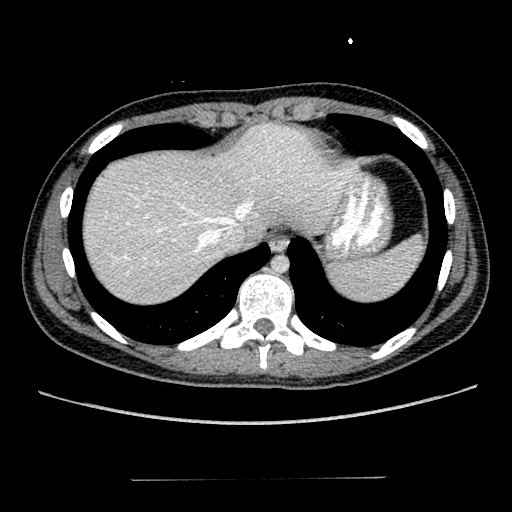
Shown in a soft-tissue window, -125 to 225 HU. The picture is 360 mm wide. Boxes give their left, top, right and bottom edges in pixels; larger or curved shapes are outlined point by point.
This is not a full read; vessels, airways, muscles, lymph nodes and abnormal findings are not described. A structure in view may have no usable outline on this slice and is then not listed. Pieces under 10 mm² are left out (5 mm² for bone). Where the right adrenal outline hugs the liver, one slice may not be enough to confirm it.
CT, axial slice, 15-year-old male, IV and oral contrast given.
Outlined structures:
Vertebral canal: left=254, top=318, right=274, bottom=334
Right lung: outline (158, 124) (193, 128) (207, 138) (195, 147) (160, 147) (128, 153) (111, 159) (97, 173) (83, 203) (80, 233) (85, 260) (99, 285) (117, 300) (131, 306) (159, 306) (187, 292) (223, 260) (263, 245) (269, 249) (267, 260) (243, 279) (233, 304) (218, 321) (173, 343) (140, 341) (104, 318) (80, 286) (68, 239) (68, 218) (74, 192) (91, 158) (124, 133)
Left lung: outline (331, 114) (359, 116) (396, 128) (425, 155) (441, 188) (447, 235) (431, 297) (406, 327) (372, 345) (333, 341) (303, 322) (296, 309) (288, 247) (294, 241) (307, 244) (327, 285) (341, 299) (353, 304) (378, 304) (404, 289) (426, 257) (430, 243) (428, 201) (418, 177) (402, 158) (388, 150) (360, 153) (328, 120)
Esophagus: left=269, top=237, right=286, bottom=252
Liver: outline (263, 123) (293, 126) (307, 135) (334, 166) (350, 160) (361, 168) (347, 180) (323, 231) (309, 235) (287, 226) (271, 227) (258, 244) (222, 257) (183, 292) (159, 303) (128, 303) (105, 289) (90, 267) (82, 240) (84, 209) (100, 172) (126, 156) (160, 150) (204, 157) (220, 156) (229, 152) (250, 129)
Spleen: outline (418, 233) (423, 238) (421, 257) (409, 279) (389, 297) (372, 303) (352, 301) (339, 295) (330, 286) (323, 267) (325, 264) (377, 256)
Stomach: outline (362, 172) (377, 177) (387, 190) (392, 213) (389, 240) (381, 251) (372, 255) (327, 260) (320, 249) (321, 240) (348, 184)
Bone: left=60, top=189, right=72, bottom=215; left=62, top=249, right=73, bottom=275; outline (112, 126) (119, 126) (120, 128) (117, 134) (98, 149) (91, 151) (90, 145) (92, 142) (102, 132); outline (93, 313) (97, 314) (107, 322) (121, 336) (123, 341) (119, 341) (106, 333) (92, 317); outline (260, 274) (281, 280) (290, 289) (291, 305) (286, 326) (297, 334) (299, 332) (291, 322) (292, 318) (296, 317) (310, 331) (331, 342) (332, 349) (318, 349) (304, 343) (301, 353) (292, 353) (282, 341) (268, 339) (267, 336) (275, 325) (267, 317) (260, 317) (253, 324) (262, 337) (249, 338) (238, 347) (224, 347) (221, 337) (193, 349) (180, 347) (183, 342) (208, 330) (233, 310) (237, 317) (227, 326) (230, 328) (238, 325) (242, 320) (240, 291) (250, 278); left=260, top=346, right=268, bottom=367; outline (409, 329) (413, 330) (413, 333) (407, 341) (382, 357) (373, 357) (373, 354) (376, 353) (391, 338); outline (396, 118) (404, 120) (416, 128) (425, 139) (425, 146) (420, 146) (406, 135) (396, 123); outline (448, 252) (451, 255) (451, 264) (445, 282) (443, 286) (440, 288) (438, 285) (440, 271) (444, 257); left=444, top=191, right=455, bottom=222
Body surface (skin): outline (304, 82) (349, 84) (386, 95) (421, 117) (458, 158) (479, 206) (489, 254) (485, 302) (474, 323) (461, 337) (414, 365) (382, 379) (354, 387) (300, 393) (268, 388) (261, 392) (221, 387) (178, 387) (133, 377) (68, 351) (40, 328) (30, 312) (22, 286) (24, 238) (46, 177) (60, 156) (83, 132) (117, 108) (157, 94) (191, 88) (236, 90)